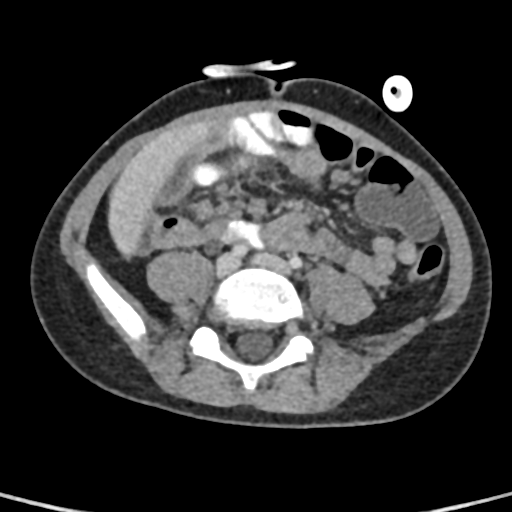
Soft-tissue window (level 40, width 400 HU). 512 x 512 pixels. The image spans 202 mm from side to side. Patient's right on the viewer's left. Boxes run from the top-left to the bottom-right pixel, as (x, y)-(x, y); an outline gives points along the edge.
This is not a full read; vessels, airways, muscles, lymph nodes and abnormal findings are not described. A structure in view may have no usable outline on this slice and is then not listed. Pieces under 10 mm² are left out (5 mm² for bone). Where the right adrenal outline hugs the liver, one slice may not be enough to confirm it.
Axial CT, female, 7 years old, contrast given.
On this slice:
Liver: outline (207, 122) (213, 124) (210, 131) (174, 165) (147, 212) (132, 252) (128, 255) (123, 253) (115, 244) (109, 226) (110, 198) (118, 178) (133, 158) (157, 137) (177, 128)
Small intestine: outline (274, 106) (294, 108) (311, 119) (310, 141) (326, 167) (321, 189) (298, 179) (283, 162) (274, 158) (269, 170) (227, 177) (206, 187) (196, 186) (182, 202) (207, 200) (213, 206) (225, 203) (230, 208) (226, 216) (229, 220) (255, 223) (264, 223) (288, 212) (303, 211) (309, 215) (307, 227) (312, 232) (325, 228) (346, 246) (368, 255) (375, 252) (372, 248) (374, 238) (390, 237) (396, 243) (407, 239) (415, 245) (414, 259) (409, 264) (395, 261) (394, 270) (387, 276) (390, 284) (371, 285) (325, 257) (297, 251) (258, 249) (244, 241) (164, 247) (143, 256) (135, 253) (148, 215) (168, 177) (181, 158) (209, 136) (217, 119)
Large intestine: outline (317, 122) (326, 123) (355, 141) (371, 146) (378, 156) (388, 154) (401, 161) (436, 210) (439, 219) (437, 234) (427, 241) (416, 241) (395, 227) (379, 225) (361, 217) (356, 211) (355, 197) (366, 182) (367, 169) (354, 171) (349, 164) (324, 161) (312, 140) (312, 130); outline (430, 243) (437, 243) (441, 245) (444, 249) (443, 264) (441, 270) (431, 277) (415, 282) (410, 282) (408, 280) (409, 270) (413, 266) (420, 252) (425, 246)
Bones: outline (91, 265) (97, 269) (108, 284) (141, 319) (145, 330) (137, 338) (132, 337) (122, 327) (94, 290) (87, 275) (87, 269); outline (201, 327) (209, 328) (215, 333) (218, 339) (219, 349) (225, 356) (245, 366) (263, 366) (273, 361) (283, 352) (290, 340) (298, 335) (310, 341) (312, 350) (307, 352) (305, 359) (301, 361) (295, 361) (276, 370) (261, 374) (257, 378) (254, 387) (248, 389) (244, 385) (241, 375) (235, 369) (193, 352) (193, 347) (190, 342) (195, 332); outline (248, 269) (263, 269) (285, 278) (293, 287) (299, 300) (301, 315) (278, 322) (258, 318) (235, 318) (229, 315) (216, 301) (220, 286) (233, 274)
Skin surface: outline (243, 72) (278, 81) (317, 78) (358, 90) (419, 141) (453, 179) (473, 209) (491, 262) (493, 289) (489, 325) (475, 360) (461, 380) (423, 411) (389, 423) (321, 429) (266, 429) (194, 419) (129, 401) (97, 387) (64, 360) (40, 324) (28, 287) (32, 248) (44, 215) (80, 167) (123, 124) (161, 96) (188, 82) (213, 80)